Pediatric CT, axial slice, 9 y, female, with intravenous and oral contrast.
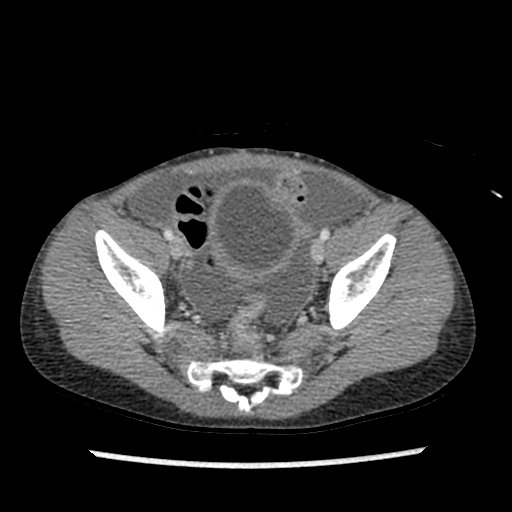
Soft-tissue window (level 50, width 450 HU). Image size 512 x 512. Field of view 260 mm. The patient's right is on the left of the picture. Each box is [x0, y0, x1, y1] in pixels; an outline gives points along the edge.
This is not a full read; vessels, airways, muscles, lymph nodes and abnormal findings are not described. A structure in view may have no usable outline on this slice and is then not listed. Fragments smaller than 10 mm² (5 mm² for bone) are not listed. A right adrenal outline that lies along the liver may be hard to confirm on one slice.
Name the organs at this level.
Large intestine, urinary bladder and rectum.
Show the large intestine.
At [171, 181, 216, 254]; [276, 170, 308, 208].
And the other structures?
- Urinary bladder: outline 241,178 254,179 270,187 289,208 297,226 298,242 292,255 280,267 264,275 250,277 230,273 220,264 212,248 209,217 212,203 224,187
- Rectum: [228, 291, 265, 355]
- Bones: outline 99,230 108,234 128,255 152,271 160,281 164,297 163,326 165,329 161,335 156,336 158,332 142,320 106,277 99,261 95,242 95,235; outline 233,360 255,361 270,364 285,370 289,370 293,367 298,368 301,370 301,381 290,393 274,393 272,390 277,390 279,388 282,377 282,373 275,369 267,371 255,381 246,383 236,381 225,372 214,369 208,375 211,383 205,390 200,390 197,385 189,380 187,371 192,362 199,362 198,365 205,369 207,365 211,363; [220, 385, 250, 411]; [251, 387, 270, 404]; outline 385,234 393,236 395,243 382,284 375,295 347,325 335,329 330,322 328,305 333,279 341,268 361,256
- Skin surface: outline 209,147 265,147 310,154 405,200 426,216 451,247 471,297 475,336 471,354 461,371 440,390 415,403 304,429 217,429 169,423 88,399 47,380 31,363 24,349 20,310 30,270 49,233 84,198 166,160